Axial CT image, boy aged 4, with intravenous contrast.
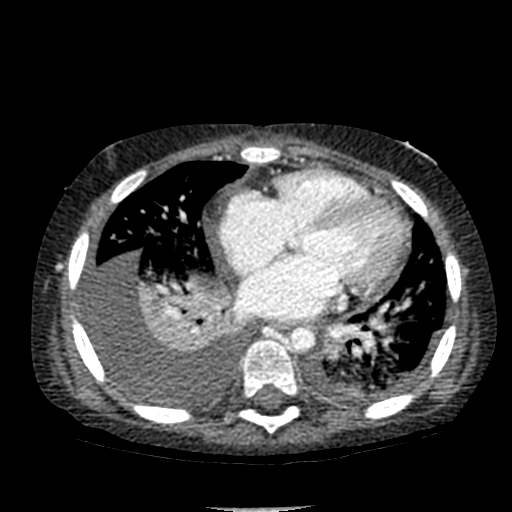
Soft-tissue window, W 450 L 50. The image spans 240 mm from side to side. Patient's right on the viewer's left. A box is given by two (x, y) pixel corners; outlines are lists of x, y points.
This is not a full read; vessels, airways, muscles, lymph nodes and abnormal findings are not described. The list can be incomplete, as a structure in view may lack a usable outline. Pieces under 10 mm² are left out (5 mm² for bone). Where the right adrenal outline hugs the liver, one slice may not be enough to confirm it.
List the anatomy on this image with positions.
Spinal canal: (255, 386)-(282, 408). Right lung: outline (193, 160) (232, 161) (246, 167) (240, 177) (214, 194) (197, 223) (203, 232) (211, 267) (191, 269) (182, 274) (160, 272) (145, 265) (137, 249) (98, 262) (96, 255) (102, 231) (118, 205) (168, 169); 21.2 cm². Left lung: outline (416, 215) (429, 225) (441, 250) (449, 304) (445, 322) (433, 337) (420, 364) (384, 387) (378, 387) (362, 379) (360, 362) (366, 354) (390, 341) (389, 302) (385, 297) (404, 265) (410, 247) (412, 220); 16.8 cm². Heart at outline (288, 168) (321, 168) (353, 174) (384, 187) (403, 206) (411, 232) (409, 255) (395, 283) (373, 304) (334, 318) (296, 317) (261, 307) (240, 293) (229, 280) (213, 240) (215, 213) (220, 200) (229, 190) (252, 176); 53.2 cm². Esophagus at (273, 321)-(293, 333). The bones are at (68, 234)-(87, 287); outline (75, 323) (80, 325) (83, 329) (93, 348) (102, 370) (102, 376) (100, 379) (97, 379) (90, 371) (78, 351) (73, 333); (112, 172)-(144, 201); (136, 406)-(187, 423); outline (292, 406) (294, 406) (297, 409) (297, 415) (286, 423) (279, 425) (271, 432) (268, 431) (263, 425) (246, 419) (240, 415) (240, 413) (243, 411) (252, 410) (261, 416) (280, 416) (288, 408); (242, 148)-(279, 162); (244, 340)-(296, 395); outline (404, 395) (410, 397) (408, 402) (402, 408) (394, 413) (377, 418) (372, 418) (367, 415) (369, 409) (374, 404) (393, 397); outline (393, 182) (403, 184) (414, 192) (424, 204) (427, 213) (423, 215) (416, 211) (397, 192) (393, 186); outline (451, 327) (453, 327) (455, 331) (455, 336) (453, 339) (451, 350) (440, 370) (435, 375) (433, 375) (432, 359) (442, 337) (446, 331); (446, 256)-(461, 299). The skin surface is at outline (288, 122) (347, 125) (403, 141) (430, 157) (458, 191) (483, 245) (496, 311) (491, 353) (461, 407) (435, 427) (394, 439) (310, 453) (238, 457) (175, 451) (127, 441) (78, 421) (54, 404) (42, 391) (32, 363) (32, 288) (46, 227) (62, 195) (79, 172) (111, 144) (160, 128) (199, 123).